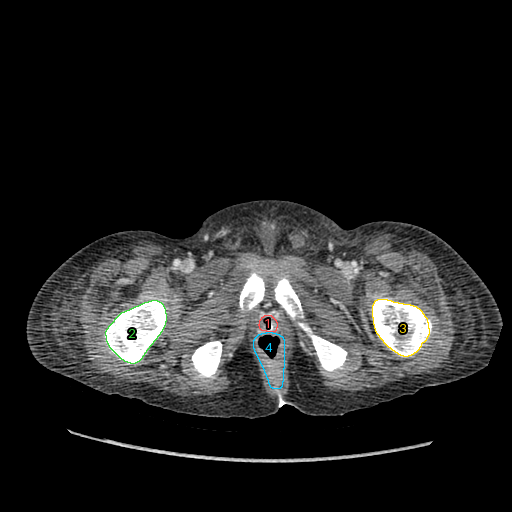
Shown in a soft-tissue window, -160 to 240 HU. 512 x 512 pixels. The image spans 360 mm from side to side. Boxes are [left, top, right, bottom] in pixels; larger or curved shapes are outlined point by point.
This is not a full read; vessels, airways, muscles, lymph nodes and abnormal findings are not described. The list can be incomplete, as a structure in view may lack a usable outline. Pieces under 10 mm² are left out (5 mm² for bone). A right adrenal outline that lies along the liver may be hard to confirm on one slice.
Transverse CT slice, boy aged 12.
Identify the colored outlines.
1: prostate
2: right proximal femur
3: left proximal femur
4: rectum
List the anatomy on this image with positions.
| Organ or tissue | Where |
|---|---|
| Rectum | [253, 332, 284, 388] |
| Prostate | [258, 315, 277, 331] |
| Right proximal femur | outline 151,300 157,300 163,304 166,313 165,325 139,361 135,363 124,361 109,347 105,331 121,312 |
| Left proximal femur | [372, 299, 429, 356] |
| Other bones | [192, 341, 221, 376]; outline 253,274 261,278 264,284 264,295 260,301 250,308 248,306 253,300 253,298 251,297 253,293 250,292 243,299 242,308 239,303 239,298 248,279; outline 282,279 287,280 300,302 301,310 291,297 287,297 287,302 291,304 292,311 295,313 294,316 289,314 275,298 274,290; outline 312,336 317,336 339,346 344,350 347,353 343,363 339,367 331,371 325,369 322,366 316,352 |
| Outer skin contour | outline 258,200 301,204 345,228 372,222 402,222 423,228 442,239 477,274 497,305 499,332 486,363 461,379 339,415 312,415 293,407 283,407 261,417 206,417 101,393 48,369 34,356 26,333 32,303 50,275 76,252 100,238 130,230 182,238 193,233 214,213 235,204 |